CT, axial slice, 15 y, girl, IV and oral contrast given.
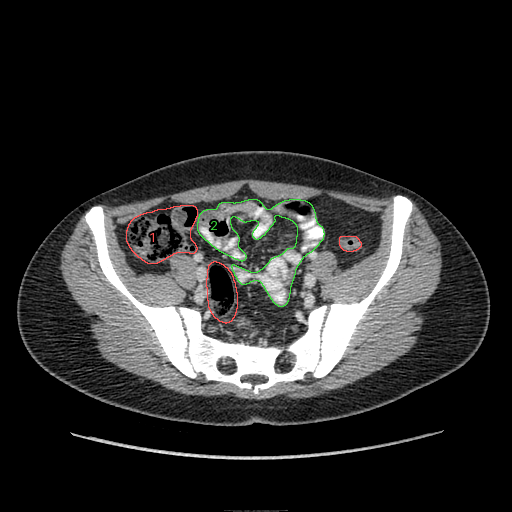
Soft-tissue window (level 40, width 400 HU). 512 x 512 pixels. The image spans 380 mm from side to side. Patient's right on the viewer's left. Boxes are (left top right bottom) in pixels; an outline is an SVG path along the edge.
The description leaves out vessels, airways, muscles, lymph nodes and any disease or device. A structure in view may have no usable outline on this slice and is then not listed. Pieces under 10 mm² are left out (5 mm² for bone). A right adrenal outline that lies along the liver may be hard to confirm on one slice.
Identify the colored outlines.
1: large intestine
2: small intestine
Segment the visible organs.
The large intestine is at outline M180 205H193L197 209V216L190 230V237L197 247L196 251L194 253L177 252L157 263L145 262L131 250L126 241L128 224L140 214Z; (206 261 237 323); (339 236 361 251). The small intestine is at outline M248 199L259 200L267 209L284 200H305L312 205L316 220L323 228V239L297 266L288 301L283 306L272 301L259 281L241 284L231 265L256 272L271 258L292 248L296 242L297 227L291 220L276 215L265 234L255 239L252 232L258 222H244L233 216L230 223L239 237L238 246L246 255L242 261L216 249L197 230L198 217L203 210L215 209L221 202L234 203Z. Skeleton at outline M396 196H402L412 204L404 226L400 261L356 324L340 359L321 377H316L313 371H306L300 379L279 381L267 388H258L257 393L254 387L265 384L269 379L263 373L241 375L240 382L251 385L241 388L231 382L208 379L201 371L189 377L170 361L145 316L102 271L93 232L85 220L92 208L98 206L102 209L107 250L114 271L140 303L151 307L172 306L178 313L181 307L195 310L200 315L201 332L219 342L278 350L273 370L277 374H287L297 360L290 348L308 331L309 315L315 309L326 307L319 330L321 338L332 304L359 303L379 281L389 259Z with a hole M180 314L190 339L189 361L183 353L187 342Z with a hole M222 355L231 356L236 361L238 370L234 374L225 376L216 369L215 362Z. Outer skin contour: outline M252 150L295 152L339 162L407 188L440 211L473 251L489 294L487 329L471 358L450 374L387 405L350 417L299 425H197L158 419L102 403L62 383L43 369L22 340L16 310L26 268L52 229L87 200L158 168L208 154Z.